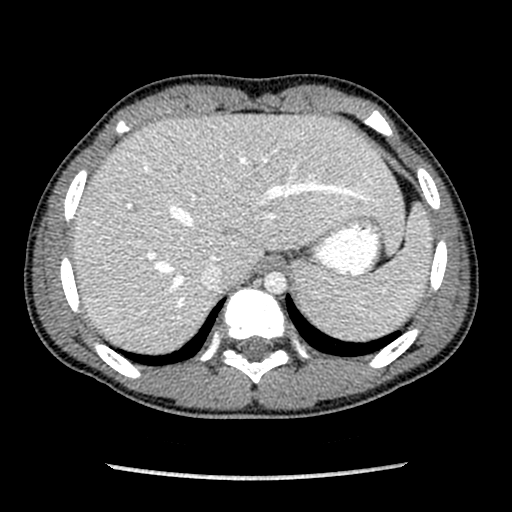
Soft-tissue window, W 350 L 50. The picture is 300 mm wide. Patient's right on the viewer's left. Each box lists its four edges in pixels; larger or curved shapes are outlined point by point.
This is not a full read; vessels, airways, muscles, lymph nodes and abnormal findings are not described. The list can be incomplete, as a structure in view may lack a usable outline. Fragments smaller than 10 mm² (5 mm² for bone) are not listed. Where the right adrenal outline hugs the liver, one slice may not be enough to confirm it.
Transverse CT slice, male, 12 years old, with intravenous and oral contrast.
Outlined structures:
Liver: outline (212, 115) (309, 115) (328, 117) (345, 124) (371, 146) (393, 178) (403, 202) (403, 236) (397, 249) (391, 254) (386, 253) (378, 223) (365, 215) (346, 221) (304, 245) (284, 250) (265, 249) (248, 275) (232, 287) (224, 283) (220, 267) (206, 265) (199, 274) (199, 283) (207, 290) (216, 291) (218, 296) (195, 331) (179, 346) (164, 353) (124, 349) (92, 325) (78, 288) (74, 246) (82, 199) (97, 171) (131, 133) (166, 118)
Right lung: left=137, top=357, right=155, bottom=362; outline (215, 309) (216, 312) (211, 326) (199, 348) (192, 355) (187, 357) (183, 355) (180, 351) (198, 335)
Spinal canal: outline (252, 336) (261, 337) (267, 343) (267, 349) (265, 353) (261, 358) (256, 360) (251, 359) (242, 351) (242, 344) (246, 339)
Esophagus: left=265, top=254, right=286, bottom=268
Left lung: outline (289, 299) (307, 324) (323, 335) (338, 342) (347, 344) (370, 344) (388, 338) (388, 340) (381, 345) (378, 344) (374, 349) (370, 351) (355, 355) (343, 355) (329, 351) (323, 351) (307, 341) (299, 331) (288, 311)
Spleen: outline (415, 200) (428, 213) (432, 258) (425, 289) (413, 315) (385, 335) (360, 341) (340, 339) (313, 324) (294, 297) (292, 260) (300, 256) (337, 274) (365, 276) (401, 249) (410, 208)
Stomach: outline (365, 217) (371, 218) (377, 224) (382, 240) (378, 261) (370, 272) (357, 276) (348, 275) (328, 269) (306, 256) (305, 250) (313, 242) (340, 226)
Bones: outline (65, 258) (68, 260) (71, 266) (76, 291) (78, 294) (78, 304) (77, 309) (75, 311) (72, 309) (66, 299) (61, 282) (60, 268) (62, 264) (61, 263); outline (81, 171) (84, 171) (86, 173) (84, 187) (73, 216) (69, 219) (66, 219) (64, 209) (66, 194) (72, 181); outline (97, 345) (106, 346) (120, 355) (138, 371) (139, 375) (137, 377) (129, 377) (114, 369) (101, 358) (96, 349); left=116, top=121, right=128, bottom=132; outline (216, 334) (218, 342) (215, 350) (208, 359) (201, 359) (202, 356) (213, 344); outline (228, 350) (231, 350) (234, 353) (241, 356) (249, 363) (260, 363) (279, 350) (285, 353) (287, 356) (287, 360) (284, 363) (274, 366) (263, 373) (259, 380) (255, 382) (240, 369) (225, 362) (226, 357) (224, 355) (224, 352); outline (240, 290) (247, 292) (253, 290) (273, 298) (283, 316) (283, 331) (280, 335) (270, 338) (251, 335) (239, 339) (229, 334) (230, 326) (225, 320) (227, 305) (230, 299); left=297, top=343, right=306, bottom=357; outline (374, 111) (377, 111) (389, 126) (391, 130) (391, 133) (389, 135) (378, 131) (365, 122) (365, 120); outline (412, 330) (417, 331) (413, 341) (396, 358) (381, 367) (374, 367) (370, 364) (386, 346) (405, 333); outline (421, 168) (428, 173) (436, 187) (439, 196) (439, 206) (437, 208) (434, 208) (427, 201) (423, 194) (418, 178) (418, 171); outline (441, 241) (445, 244) (446, 247) (446, 265) (442, 281) (439, 286) (435, 289) (431, 284) (430, 275) (434, 254) (436, 252) (438, 244)
Skin surface: outline (184, 74) (225, 74) (249, 78) (287, 74) (334, 76) (371, 90) (399, 114) (449, 177) (465, 210) (475, 245) (479, 273) (477, 306) (467, 334) (448, 359) (411, 383) (343, 411) (292, 419) (203, 419) (166, 413) (137, 403) (70, 368) (44, 345) (28, 314) (23, 269) (30, 224) (46, 185) (71, 149) (115, 103) (150, 82)